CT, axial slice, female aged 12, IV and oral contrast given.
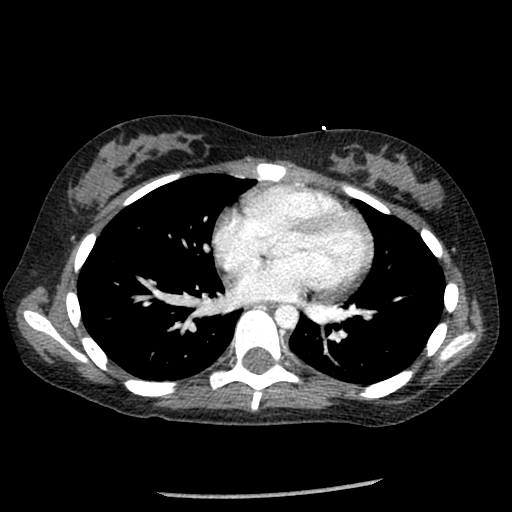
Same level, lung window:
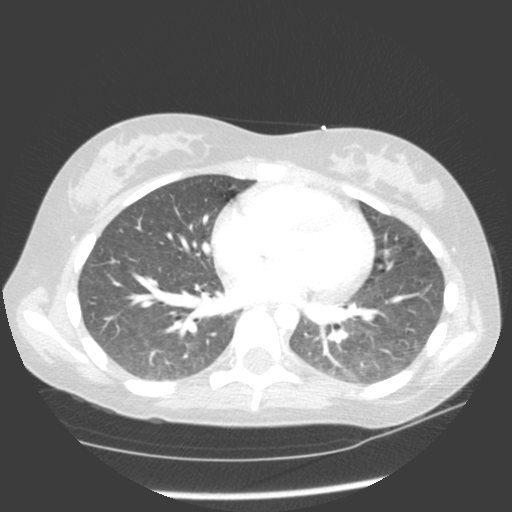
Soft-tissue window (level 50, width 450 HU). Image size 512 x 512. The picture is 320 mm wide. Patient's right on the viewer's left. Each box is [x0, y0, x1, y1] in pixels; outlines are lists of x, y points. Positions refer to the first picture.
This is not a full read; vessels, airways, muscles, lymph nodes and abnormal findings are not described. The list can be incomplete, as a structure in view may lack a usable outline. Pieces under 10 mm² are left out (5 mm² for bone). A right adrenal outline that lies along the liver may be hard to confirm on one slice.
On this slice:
Right breast at outline 160,128 182,128 202,134 211,144 211,155 198,158 177,152 156,153 145,161 122,191 98,207 81,206 68,197 69,186 105,141 125,132. The right lung is at outline 200,174 223,174 253,182 222,208 215,218 209,240 201,244 203,252 213,261 222,290 211,295 208,291 201,291 196,283 194,289 198,295 185,290 173,293 160,289 154,279 135,274 134,277 149,292 133,293 129,298 133,305 139,304 143,308 162,302 188,309 184,317 165,330 167,333 176,331 180,337 187,332 195,334 197,320 230,315 235,320 233,334 225,348 195,373 174,378 141,377 116,362 86,328 78,297 80,273 102,231 126,207 157,188. Heart at outline 266,183 290,183 313,188 343,202 363,220 372,238 371,255 361,277 344,296 327,303 303,304 247,302 232,293 216,261 214,233 222,215 235,201 251,188. Spinal canal: [243, 346, 274, 374]. Esophagus: [263, 302, 279, 309]. Left lung: outline 301,320 305,323 310,322 317,327 319,332 315,339 321,342 321,354 323,356 326,356 333,364 333,366 335,368 338,368 337,370 334,368 324,369 321,366 313,365 302,358 292,349 290,346 290,338; outline 360,203 392,216 412,229 443,275 441,312 419,352 405,367 371,381 361,380 342,365 328,347 330,342 339,347 349,336 348,324 358,318 370,322 381,313 373,307 362,307 352,299 368,277 376,254 374,234 360,210 with a hole 396,295 407,297 391,302 390,299. Left breast at outline 351,143 384,146 404,152 420,179 438,179 445,195 444,205 437,210 424,209 329,169 325,162 328,154 340,146. Bones at outline 27,310 35,312 44,317 51,324 60,337 72,348 82,354 86,358 86,361 79,360 49,334 33,328 24,317 24,312; [66, 292, 80, 326]; outline 90,234 93,234 95,236 95,240 84,261 76,270 74,267 75,255 80,244; outline 87,337 90,338 104,353 106,357 105,369 99,367 84,349 82,340; outline 175,174 179,175 175,179 159,185 130,203 124,204 127,198 145,185 165,176; [125, 380, 174, 396]; outline 254,309 265,312 272,319 278,335 280,356 276,360 265,348 255,346 243,355 241,364 248,371 258,375 277,364 298,379 297,381 277,381 259,389 261,396 255,409 252,408 251,402 256,390 251,386 234,380 213,388 210,382 210,377 214,373 227,372 237,363 235,348 237,326 242,316; [257, 164, 285, 181]; outline 345,186 367,194 383,204 389,212 385,213 365,201 348,194 344,189; outline 405,371 411,372 410,377 403,385 392,392 375,398 368,398 361,395 371,385 391,378; outline 422,230 427,230 430,232 439,242 442,249 442,253 440,256 435,255 424,241 421,235; outline 440,324 445,324 446,326 445,337 440,346 431,355 428,355 428,340 434,330; outline 465,333 473,334 474,335 472,340 449,357 441,359 440,356 444,349 454,339; [444, 283, 458, 311]. The skin surface is at outline 160,114 200,116 266,136 333,128 371,130 403,140 427,154 445,170 465,196 489,252 497,292 499,327 485,362 460,387 430,409 406,421 381,427 351,423 216,425 135,417 85,399 38,376 20,354 3,292 24,251 46,195 67,162 94,137 122,122.